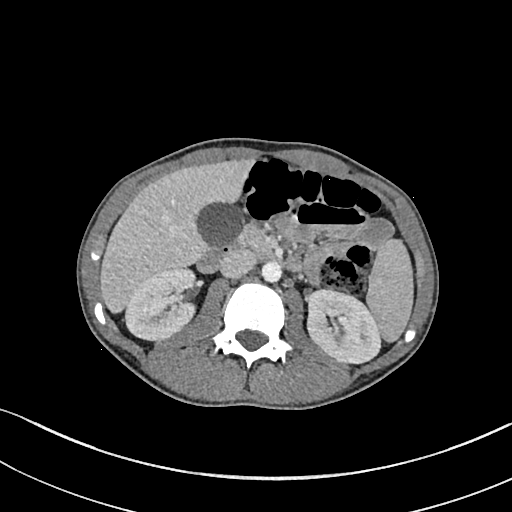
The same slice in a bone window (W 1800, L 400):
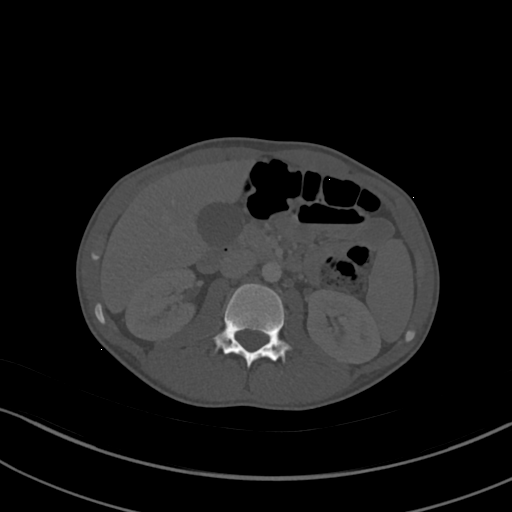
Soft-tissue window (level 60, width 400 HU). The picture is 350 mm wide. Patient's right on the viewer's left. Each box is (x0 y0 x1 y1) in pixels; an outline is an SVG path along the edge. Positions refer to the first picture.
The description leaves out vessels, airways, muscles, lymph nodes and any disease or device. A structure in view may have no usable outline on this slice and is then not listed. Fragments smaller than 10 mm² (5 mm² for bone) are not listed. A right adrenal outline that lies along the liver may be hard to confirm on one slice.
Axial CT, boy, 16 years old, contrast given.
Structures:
[{"structure": "liver", "location": ["outline M248 158L254 160L245 174L237 199L233 202L210 199L195 213L193 225L205 246L202 255L189 265L167 267L145 276L134 286L124 306L117 312L110 311L101 292L102 263L112 231L134 198L152 182L177 170Z"]},
{"structure": "right kidney", "location": ["outline M180 268L190 269L195 276L193 285L183 293L184 299L195 305L193 317L181 329L163 339L147 340L133 335L126 326L124 316L126 306L136 287L159 271Z"]},
{"structure": "gallbladder", "location": ["outline M211 201H224L234 204L241 211L245 221V226L242 232L235 240L217 248L205 244L195 226V218L198 211L203 205Z"]},
{"structure": "duodenum", "location": ["outline M236 241L241 247L228 251L221 259L216 272L204 274L197 269L196 264L208 250L222 248Z", "outline M272 251L277 257L283 260L290 254H299L302 257V270L300 272L290 271L282 267L276 260L272 258L260 262L255 253L258 252L270 254Z"]},
{"structure": "spinal canal", "location": ["outline M246 328L260 331L264 335V342L260 346L252 349L243 346L238 340V334L241 330Z"]},
{"structure": "pancreas", "location": ["outline M248 223L255 225L261 230L270 246L269 252L257 251L245 247L239 243L238 239L243 233L246 224Z"]},
{"structure": "large intestine", "location": ["outline M272 156L297 167L352 178L379 195L383 203L381 210L369 214L354 206L337 207L321 201H296L283 215L258 223L244 211L241 202L242 187L251 166L258 159Z", "outline M356 243L368 246L373 252V260L367 278L365 294L362 297H357L345 291L321 285L318 281V269L322 260L328 254L342 255L351 244Z"]},
{"structure": "small intestine", "location": ["outline M299 202H320L344 209L356 208L371 217L388 219L394 226V232L376 250L366 243L356 241L347 245L342 253L325 254L317 265L316 280L319 287H314L304 274L302 247L296 242L280 238L274 228L273 221L287 214L294 204Z"]},
{"structure": "left kidney", "location": ["outline M315 290L342 292L356 298L369 310L380 338L379 351L373 358L362 363L343 362L329 355L312 340L307 329V318L309 294Z"]},
{"structure": "spleen", "location": ["outline M390 239H398L407 251L413 286L409 318L402 333L392 342L386 341L382 336L366 299L376 255L381 246Z"]},
{"structure": "bones", "location": ["(94 303 105 323)", "outline M250 283L273 290L281 300L284 323L278 332V338L290 346V349L285 352L284 361L280 356L275 361L264 356L255 359L248 366L242 355L233 352L225 354L221 347L216 350L214 337L225 328L224 312L230 298L240 286Z with a hole M246 327L263 332L269 337V341L255 351L246 350L234 337L237 331Z", "(406 330 414 341)"]},
{"structure": "skin surface", "location": ["outline M219 138H252L324 146L376 172L408 196L429 236L437 262L439 287L433 318L424 339L395 370L362 391L317 407H209L180 401L152 387L97 339L84 316L76 277L82 238L97 207L110 189L131 172L187 146Z"]}]